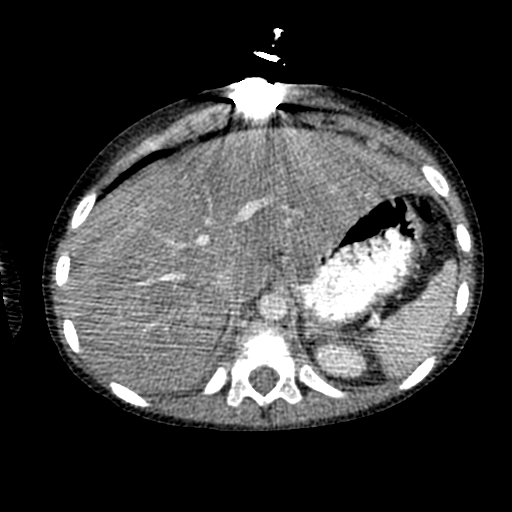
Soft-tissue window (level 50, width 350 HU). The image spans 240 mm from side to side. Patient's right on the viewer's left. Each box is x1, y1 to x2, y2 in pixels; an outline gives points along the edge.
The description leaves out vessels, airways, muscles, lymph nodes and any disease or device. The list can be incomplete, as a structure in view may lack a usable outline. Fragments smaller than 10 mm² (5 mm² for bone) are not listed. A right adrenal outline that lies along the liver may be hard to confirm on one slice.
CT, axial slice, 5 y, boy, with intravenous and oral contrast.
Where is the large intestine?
At x1=415 y1=200 x2=436 y2=225.
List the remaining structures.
Spinal canal: outline [262, 366, 271, 368, 277, 375, 277, 381, 273, 387, 266, 392, 256, 390, 250, 384, 248, 379, 250, 373, 254, 369]
Liver: outline [268, 127, 308, 128, 373, 148, 410, 169, 424, 183, 423, 190, 419, 194, 391, 193, 380, 198, 308, 265, 278, 277, 249, 295, 239, 306, 207, 368, 191, 385, 174, 391, 155, 391, 112, 377, 94, 362, 84, 347, 70, 302, 72, 261, 91, 215, 119, 185, 154, 162, 230, 134]
Spleen: outline [450, 258, 454, 258, 457, 265, 453, 302, 435, 345, 422, 361, 406, 373, 388, 373, 368, 347, 372, 329, 388, 315, 417, 298]
Stomach: outline [394, 195, 407, 200, 419, 227, 422, 254, 417, 265, 368, 318, 345, 325, 312, 318, 304, 304, 304, 290, 310, 278, 361, 215]
Left adrenal gland: x1=305 y1=320 x2=330 y2=339
Left kidney: outline [329, 342, 345, 342, 362, 350, 367, 356, 367, 368, 365, 372, 356, 377, 333, 377, 322, 371, 316, 362, 315, 353, 321, 344]
Bones: x1=55 y1=255 x2=69 y2=285; x1=63 y1=320 x2=78 y2=351; x1=72 y1=195 x2=94 y2=227; x1=111 y1=382 x2=146 y2=405; x1=205 y1=368 x2=226 y2=393; outline [268, 329, 275, 336, 280, 336, 283, 339, 294, 365, 293, 383, 301, 397, 300, 399, 291, 403, 283, 397, 277, 397, 259, 404, 251, 396, 244, 395, 236, 405, 228, 403, 228, 397, 233, 387, 232, 368, 237, 360, 248, 357, 244, 353, 248, 349, 244, 344, 261, 331, 265, 332] with a hole [263, 363, 273, 367, 280, 376, 276, 386, 264, 397, 255, 391, 247, 380, 249, 372]; outline [305, 365, 309, 366, 318, 377, 328, 385, 339, 391, 342, 395, 338, 397, 327, 395, 321, 391, 314, 389, 303, 381, 300, 378, 300, 370]; x1=400 y1=358 x2=434 y2=388; x1=423 y1=166 x2=448 y2=195; x1=456 y1=225 x2=470 y2=251; x1=456 y1=282 x2=468 y2=313
Skin surface: x1=1 y1=248 x2=19 y2=309; outline [247, 78, 338, 86, 377, 98, 425, 129, 450, 157, 465, 184, 477, 216, 483, 246, 483, 286, 475, 322, 461, 351, 444, 371, 419, 391, 387, 409, 350, 421, 289, 430, 224, 431, 169, 425, 130, 413, 91, 389, 67, 366, 52, 339, 41, 296, 42, 263, 54, 220, 82, 172, 114, 137, 148, 114, 183, 98, 217, 90]